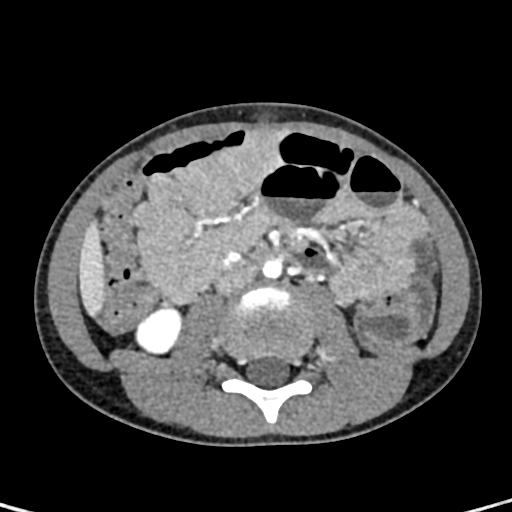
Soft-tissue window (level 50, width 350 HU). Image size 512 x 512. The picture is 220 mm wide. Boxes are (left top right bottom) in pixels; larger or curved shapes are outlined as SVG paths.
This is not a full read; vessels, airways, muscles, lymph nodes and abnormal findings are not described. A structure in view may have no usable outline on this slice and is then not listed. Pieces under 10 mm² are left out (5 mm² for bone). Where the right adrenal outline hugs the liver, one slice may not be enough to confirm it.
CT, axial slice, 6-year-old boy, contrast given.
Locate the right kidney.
At (135 307 181 353).
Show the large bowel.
Outline M233 129L246 132V139L241 145L213 153L168 175H152L143 182L139 199L132 209V226L139 267L147 282L158 290L159 300L130 331L119 335L108 333L96 321L104 302L108 254L100 233L104 214L102 200L123 177L133 174L153 154Z; outline M415 235L428 237L433 245L432 282L435 303L431 323L411 343L387 351L368 349L357 338L354 318L359 312L369 308L382 293L398 287L409 276L413 264L404 253V248Z.
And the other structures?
- Liver: (79 220 103 316)
- Small bowel: outline M253 129L297 131L321 136L377 157L399 177L403 198L421 211L429 223L426 232L412 234L405 241L402 252L411 267L399 284L384 289L370 303L344 301L336 296L323 272H304L282 253L255 259L251 256L253 247L226 253L221 261L220 275L213 282L205 283L193 300L182 305L172 303L147 279L140 265L134 215L135 208L147 197L146 180L172 176L216 154L241 147Z
- Bone: outline M229 379H238L262 390L269 391L292 384L298 380H304L310 384L311 389L307 393L294 394L284 400L277 411L275 421L272 423L266 419L261 408L246 395L239 392H227L223 389L222 384Z; (241 289 288 308)
- Body surface (skin): outline M248 102L312 106L345 116L375 131L412 157L433 177L459 213L473 244L481 279V311L467 357L434 396L402 417L372 431L337 441L301 445L222 447L169 439L126 425L85 403L61 381L41 345L34 313L38 260L56 215L77 185L112 152L163 122L203 108Z